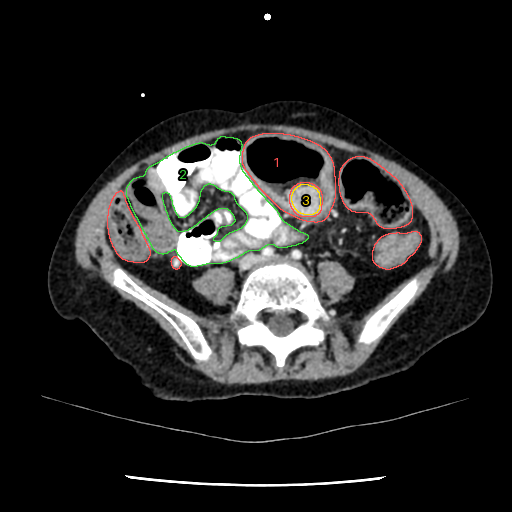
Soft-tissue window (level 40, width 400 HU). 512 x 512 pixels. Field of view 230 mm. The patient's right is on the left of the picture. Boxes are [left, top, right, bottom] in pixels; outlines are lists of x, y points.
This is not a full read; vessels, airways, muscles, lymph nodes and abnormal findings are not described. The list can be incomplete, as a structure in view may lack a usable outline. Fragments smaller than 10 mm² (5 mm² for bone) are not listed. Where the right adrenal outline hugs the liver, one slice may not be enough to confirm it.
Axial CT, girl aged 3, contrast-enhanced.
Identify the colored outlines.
1: large intestine
2: small intestine
3: rectum
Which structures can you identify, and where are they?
- Small intestine: outline 220,136 241,141 239,162 242,170 285,222 308,235 305,241 287,247 268,244 226,262 197,266 186,264 174,249 162,254 152,248 126,196 127,185 133,178 142,176 149,166 173,152 199,142 213,144 with a hole 209,183 230,192 247,215 240,228 219,241 213,239 218,229 235,221 227,208 218,208 187,230 178,231 171,223 162,199 162,194 168,193 176,214 185,217 196,207 201,190
- Large intestine: [107, 190, 150, 262]; [170, 256, 181, 269]; outline 262,133 298,136 327,151 334,166 335,198 324,220 306,221 283,211 245,170 242,164 244,144 250,137 with a hole 301,182 311,183 321,192 321,209 314,216 301,216 290,205 291,189; outline 355,156 370,158 399,181 412,205 412,218 408,224 396,228 383,228 369,213 351,211 345,206 339,192 339,171 348,159; [372, 231, 421, 269]
- Rectum: [291, 184, 320, 214]
- Bones: outline 117,269 120,269 146,293 193,320 211,351 208,357 206,359 196,358 177,330 164,316 145,302 115,285 113,282 114,272; outline 283,264 296,268 305,276 326,317 320,315 312,324 314,328 322,331 323,338 315,345 306,344 293,349 286,356 283,365 279,366 275,356 265,346 248,345 240,341 238,331 253,322 243,313 236,311 248,277 265,266 with a hole 271,306 297,307 304,314 303,325 284,335 271,334 257,318 263,308; outline 413,280 415,280 417,285 415,293 392,318 381,334 368,343 360,341 360,336 367,321
- Skin surface: outline 278,101 313,103 350,118 445,186 468,211 484,240 491,266 489,299 472,324 435,346 414,364 355,389 313,398 244,395 201,402 168,399 144,385 88,328 58,311 48,288 54,248 69,215 84,193 104,169 148,129 172,116 193,110 237,111